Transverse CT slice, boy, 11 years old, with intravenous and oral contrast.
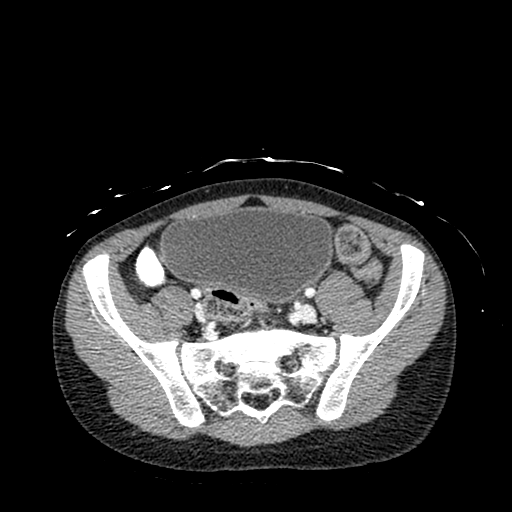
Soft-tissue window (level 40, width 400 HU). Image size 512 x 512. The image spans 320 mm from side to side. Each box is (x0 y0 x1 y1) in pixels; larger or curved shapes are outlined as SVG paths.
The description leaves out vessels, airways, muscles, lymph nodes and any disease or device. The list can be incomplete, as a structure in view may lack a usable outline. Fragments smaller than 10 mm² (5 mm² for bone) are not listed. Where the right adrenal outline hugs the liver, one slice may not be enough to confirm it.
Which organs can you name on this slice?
Small intestine, urinary bladder and large intestine.
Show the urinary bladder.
Outline M241 209L276 210L324 220L330 230L331 253L322 273L289 300L273 303L242 289L187 281L167 267L161 256L160 241L170 224Z.
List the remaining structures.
Small intestine: (135 247 163 285)
Large intestine: (202 287 267 323); (333 222 382 285)
Skeleton: outline M100 254L108 256V284L114 306L133 334L148 343L172 340L178 343L175 354L181 374L203 416V421L198 425L190 427L179 421L153 372L96 307L87 288L83 267Z; outline M261 330H289L332 338L336 344L335 358L326 369L317 373L322 382L302 408L282 404L263 423L238 409L224 415L215 413L202 402L182 369V345L213 342L234 334Z with a hole M295 348L302 358L303 367L292 372L278 368L274 363L277 358Z with a hole M221 356L224 362L232 361L239 365L231 379L218 374L213 367L214 361Z with a hole M294 377L302 380L304 388V400L298 404L283 396L282 382Z with a hole M225 381H234L238 385V405L233 410H224L220 405L226 397L221 387Z with a hole M262 393L278 399L263 411L242 402L248 395L252 397Z; outline M403 244L417 248L423 253L424 258L414 300L356 372L341 414L334 419L324 420L316 412L326 383L339 365L340 336L368 335L380 327L390 314L401 283Z
Outer skin contour: outline M254 177L309 182L391 214L416 229L443 264L453 293L457 324L453 377L436 423L405 454L386 462L344 470L176 471L141 463L112 450L86 431L70 411L56 375L52 321L62 282L81 247L107 227L160 200L215 182Z